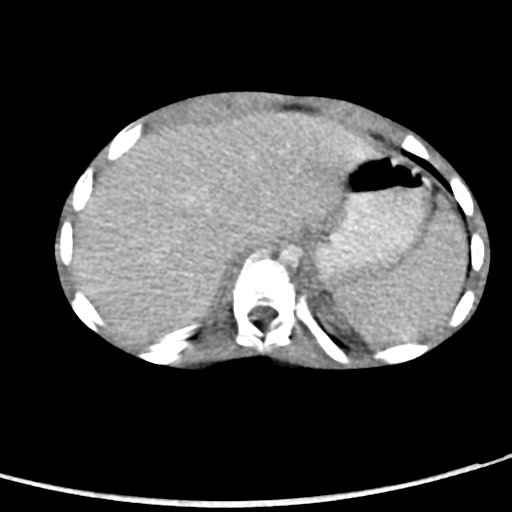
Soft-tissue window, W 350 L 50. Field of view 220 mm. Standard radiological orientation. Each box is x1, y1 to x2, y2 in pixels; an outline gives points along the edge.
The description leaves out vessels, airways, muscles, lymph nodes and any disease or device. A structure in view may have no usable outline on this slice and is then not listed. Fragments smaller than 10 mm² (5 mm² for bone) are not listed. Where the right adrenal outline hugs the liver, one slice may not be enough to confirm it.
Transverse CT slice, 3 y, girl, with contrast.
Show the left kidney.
At x1=322 y1=306 x2=345 y2=329.
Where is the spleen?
Outline [437, 194, 441, 194, 457, 214, 466, 240, 466, 269, 457, 297, 443, 321, 430, 332, 391, 345, 373, 346, 338, 310, 332, 291, 345, 281, 388, 272, 399, 265, 424, 234, 434, 213].
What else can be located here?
Liver: outline [268, 112, 295, 112, 329, 120, 366, 142, 377, 153, 365, 155, 348, 166, 342, 176, 335, 205, 317, 223, 296, 228, 238, 252, 226, 266, 206, 312, 199, 319, 153, 334, 131, 334, 116, 327, 83, 292, 74, 274, 76, 226, 98, 180, 116, 161, 151, 134]
Right adrenal gland: x1=208 y1=288 x2=222 y2=316
Spinal canal: x1=250 y1=305 x2=277 y2=328
Esophagus: x1=291 y1=230 x2=312 y2=244
Stomach: outline [375, 155, 401, 159, 427, 178, 429, 201, 423, 229, 415, 244, 392, 265, 326, 285, 321, 281, 309, 251, 314, 233, 336, 207, 348, 169, 357, 161]
Left adrenal gland: x1=310 y1=276 x2=323 y2=303
Skeleton: x1=60 y1=222 x2=72 y2=263; x1=73 y1=169 x2=91 y2=209; outline [77, 293, 80, 293, 85, 297, 102, 321, 101, 324, 95, 321, 93, 323, 95, 327, 94, 329, 88, 324, 86, 324, 79, 317, 79, 315, 73, 307, 73, 302, 76, 298]; outline [137, 125, 140, 126, 138, 138, 126, 151, 118, 157, 110, 159, 108, 157, 109, 148, 115, 138, 122, 131, 127, 131]; outline [193, 325, 194, 327, 186, 333, 187, 335, 182, 340, 187, 344, 177, 353, 178, 356, 173, 361, 166, 363, 154, 362, 142, 356, 142, 354, 150, 352, 152, 350, 151, 347, 155, 344, 158, 344, 166, 335, 176, 330]; outline [265, 259, 283, 267, 293, 289, 294, 304, 296, 306, 303, 298, 312, 319, 347, 361, 339, 361, 326, 352, 308, 325, 298, 316, 295, 308, 294, 321, 287, 336, 288, 343, 279, 345, 275, 342, 269, 348, 259, 349, 255, 344, 243, 345, 237, 341, 239, 325, 234, 313, 236, 284, 248, 263] with a hole [257, 303, 267, 303, 279, 312, 279, 316, 275, 320, 272, 319, 262, 332, 255, 328, 246, 316, 249, 309]; x1=376 y1=344 x2=427 y2=362; x1=402 y1=136 x2=428 y2=158; x1=451 y1=178 x2=472 y2=214; x1=451 y1=291 x2=473 y2=325; x1=471 y1=234 x2=483 y2=269
Outer skin contour: outline [228, 90, 319, 95, 359, 104, 413, 131, 461, 177, 483, 216, 490, 256, 481, 299, 470, 319, 456, 334, 418, 359, 371, 372, 326, 375, 265, 366, 194, 371, 165, 367, 129, 355, 101, 339, 78, 318, 63, 294, 55, 262, 58, 219, 73, 184, 95, 154, 136, 118, 183, 98]